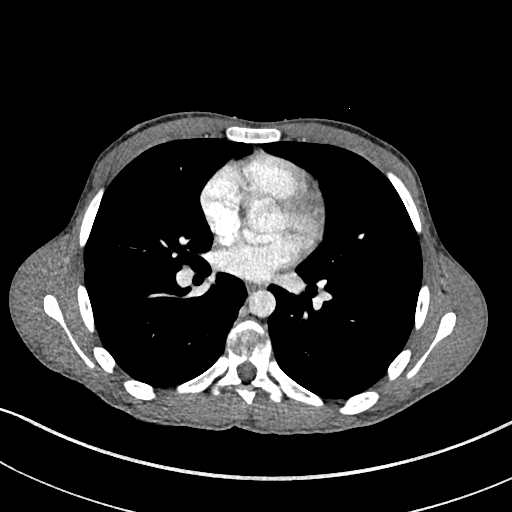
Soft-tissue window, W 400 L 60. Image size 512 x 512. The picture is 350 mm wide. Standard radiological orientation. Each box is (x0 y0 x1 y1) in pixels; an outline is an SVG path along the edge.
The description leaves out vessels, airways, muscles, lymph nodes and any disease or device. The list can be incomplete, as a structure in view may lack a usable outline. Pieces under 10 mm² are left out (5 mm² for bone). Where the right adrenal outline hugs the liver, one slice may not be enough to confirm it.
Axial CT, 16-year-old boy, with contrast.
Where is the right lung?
Outline M195 138L241 142L250 151L227 159L199 192V205L212 239L206 251L197 250L196 253L209 265V273L197 285L193 280L198 272L188 263H183L175 273V282L180 288H186V293L177 295L159 291L145 297L197 298L216 285L219 274H228L243 283L245 298L225 336L219 356L204 371L186 381L156 387L125 371L104 346L86 288L84 252L100 203L112 181L143 152L167 142Z with a hole M181 235L191 238L186 246L177 241Z with a hole M159 238L180 255L173 258L171 253L159 242Z.
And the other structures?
Heart: outline M256 152L282 158L309 173L319 187L325 209L320 242L287 278L278 282L245 279L218 270L208 261L214 236L200 203L201 192L223 165Z
Spinal canal: outline M243 362H250L254 365L256 373L252 379L244 380L239 377L237 367Z
Esophagus: (246 282 266 292)
Left lung: outline M272 142L328 144L365 159L389 181L417 235L421 251V284L409 335L382 376L366 389L347 397H324L307 389L282 370L274 355L268 318L276 308V298L269 286L274 284L296 296L306 290L307 284L296 269L324 239L327 214L318 178L293 161L267 151L265 145Z with a hole M322 277L328 280L325 289L333 297L315 310L311 306V298L317 292L316 281Z
Bones: outline M47 295H51L55 298L67 330L84 355L93 364V367H90L76 351L68 334L61 324L45 312L43 300Z; outline M80 286H82L85 289L91 307V314L93 318L92 331H90L86 326L80 313L77 297L78 288Z; outline M100 191L101 197L99 200L95 216L93 218L87 238L85 242L81 245L79 236L82 220L90 203Z; outline M97 347L103 348L113 359L114 364L110 372L106 371L95 358L94 348Z; outline M130 380L141 382L150 386L154 396L150 399H140L135 397L126 389L124 385L126 382Z; outline M267 341L270 344L268 360L270 362L274 361L284 374L317 396L322 403L321 405L315 406L289 396L268 369L266 376L280 392L279 401L273 400L269 391L252 384L256 377L257 368L248 358L236 366L237 376L240 380L238 384L218 385L219 381L228 372L226 368L200 391L180 392L178 390L179 386L203 374L221 357L227 358L229 349L238 356H241L244 350V354L249 358L257 346H264Z; outline M233 127L251 129H275L279 132V137L276 140L263 142L237 141L231 139L228 136V129Z; outline M246 322H252L260 327L263 330V332L260 333L257 331H250L248 333H244L242 331L236 334L234 340L230 339L229 342V335L231 331L238 324H243Z; (237 389 254 404); outline M365 392H374L378 396L375 402L367 409L351 414H346L340 411L349 399L353 396Z; outline M390 173L395 176L408 191L419 216L421 225L419 231L414 226L402 198L390 180L388 176V174Z; outline M406 350H408L410 353L408 362L402 371L394 379H390L388 372L390 364L400 353Z; outline M449 312H452L455 315V323L452 330L433 346L418 370L411 377H408L407 374L430 348L436 336L441 319Z; outline M424 286L427 287L429 292V303L423 323L417 328L415 321L416 307L418 303L420 290Z
Skin surface: outline M176 112H212L254 122L290 121L294 118L335 120L361 128L399 151L419 178L441 242L474 280L485 301V335L467 366L442 387L371 425L326 435H270L246 429L213 431L143 421L106 403L81 384L44 365L25 344L12 320L9 295L14 275L32 253L66 226L90 172L104 150L134 126Z